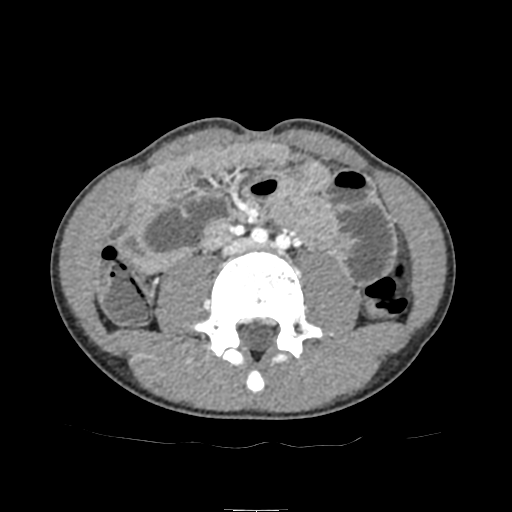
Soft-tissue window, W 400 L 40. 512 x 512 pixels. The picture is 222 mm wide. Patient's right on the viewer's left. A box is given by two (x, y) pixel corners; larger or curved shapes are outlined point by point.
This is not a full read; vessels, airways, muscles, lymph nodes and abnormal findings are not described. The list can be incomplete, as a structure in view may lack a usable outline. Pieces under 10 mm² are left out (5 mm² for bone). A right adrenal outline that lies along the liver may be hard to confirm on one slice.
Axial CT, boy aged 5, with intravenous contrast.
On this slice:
| Structure | Location |
|---|---|
| Small intestine | outline (237, 141) (274, 143) (309, 156) (332, 172) (352, 168) (368, 174) (395, 230) (396, 254) (391, 270) (357, 286) (328, 250) (306, 246) (300, 236) (289, 228) (263, 224) (260, 210) (240, 195) (240, 187) (253, 169) (245, 163) (205, 177) (209, 185) (223, 190) (233, 206) (247, 215) (245, 223) (229, 226) (228, 230) (234, 237) (216, 249) (202, 247) (155, 273) (145, 274) (138, 270) (109, 237) (109, 231) (141, 176) (150, 168) (180, 154) |
| Large intestine | outline (103, 243) (113, 244) (120, 251) (143, 284) (151, 306) (151, 320) (148, 323) (139, 326) (118, 326) (102, 310) (96, 297) (95, 286) (98, 252); (362, 256)-(410, 319) |
| Bones | outline (251, 252) (273, 254) (290, 266) (303, 296) (304, 319) (321, 331) (319, 337) (306, 337) (301, 341) (302, 350) (298, 357) (278, 348) (276, 340) (280, 325) (273, 318) (253, 317) (236, 323) (239, 344) (234, 349) (242, 357) (237, 364) (216, 355) (210, 347) (210, 336) (195, 328) (211, 315) (212, 289) (225, 264); (247, 371)-(263, 391) |
| Skin surface | outline (207, 118) (226, 119) (253, 128) (295, 119) (330, 125) (415, 182) (441, 214) (451, 239) (455, 264) (447, 310) (412, 362) (376, 393) (348, 407) (306, 418) (224, 419) (189, 415) (156, 405) (119, 385) (85, 354) (68, 331) (58, 311) (51, 283) (52, 247) (66, 211) (78, 194) (109, 167) (167, 132) |